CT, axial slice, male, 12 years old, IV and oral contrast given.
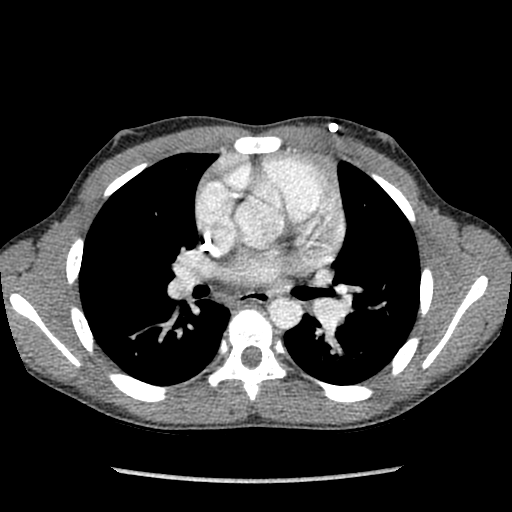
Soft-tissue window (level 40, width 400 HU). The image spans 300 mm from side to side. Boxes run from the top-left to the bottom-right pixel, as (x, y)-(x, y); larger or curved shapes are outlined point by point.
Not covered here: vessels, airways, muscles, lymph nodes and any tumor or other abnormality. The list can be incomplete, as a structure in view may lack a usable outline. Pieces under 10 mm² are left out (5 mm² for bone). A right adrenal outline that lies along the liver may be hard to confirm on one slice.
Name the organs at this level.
Right lung, heart, esophagus, spinal canal and left lung.
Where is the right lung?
Outline (179, 154) (215, 155) (199, 176) (193, 193) (193, 222) (197, 239) (192, 247) (181, 245) (169, 264) (172, 277) (165, 285) (165, 294) (174, 303) (169, 316) (125, 337) (133, 341) (148, 330) (157, 328) (159, 344) (170, 332) (179, 341) (185, 328) (177, 324) (183, 306) (197, 317) (202, 312) (198, 304) (200, 300) (214, 302) (225, 308) (229, 315) (209, 361) (182, 381) (160, 385) (129, 373) (98, 342) (82, 304) (80, 270) (88, 233) (111, 196) (145, 170) with a hole (187, 321) (196, 329) (188, 330) (184, 326); (194, 286)-(208, 297).
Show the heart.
Outline (264, 153) (300, 154) (325, 164) (335, 172) (344, 216) (343, 238) (332, 258) (302, 279) (269, 285) (219, 281) (207, 273) (202, 262) (195, 215) (196, 194) (204, 180) (219, 168) (241, 158).
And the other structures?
- Esophagus: outline (257, 290) (265, 291) (270, 294) (271, 299) (267, 304) (237, 303) (234, 301) (234, 297) (240, 293)
- Spinal canal: outline (249, 346) (258, 348) (261, 353) (261, 361) (255, 367) (246, 367) (243, 365) (241, 361) (240, 357) (242, 351)
- Left lung: outline (342, 162) (370, 178) (400, 210) (413, 233) (419, 264) (417, 309) (405, 339) (381, 368) (354, 383) (331, 383) (310, 374) (295, 361) (284, 340) (286, 333) (307, 315) (316, 323) (312, 326) (314, 339) (321, 339) (337, 361) (347, 355) (337, 335) (347, 317) (357, 310) (354, 297) (365, 289) (355, 283) (334, 280) (335, 261) (344, 246) (348, 229) (338, 177) (338, 166) with a hole (383, 299) (388, 301) (388, 315) (383, 308) (373, 312) (364, 309)
- Bones: outline (13, 294) (18, 294) (21, 296) (34, 309) (49, 332) (77, 360) (78, 364) (76, 365) (71, 362) (36, 323) (14, 309) (10, 301) (10, 297); outline (78, 241) (80, 241) (82, 244) (81, 261) (77, 274) (70, 281) (66, 274) (66, 262) (71, 248); outline (74, 310) (79, 311) (83, 315) (91, 333) (91, 348) (89, 350) (82, 344) (74, 328) (72, 321) (72, 312); outline (139, 165) (143, 165) (143, 168) (138, 173) (111, 193) (106, 193) (106, 189) (114, 180); outline (118, 374) (128, 376) (146, 384) (160, 388) (163, 392) (163, 397) (158, 401) (143, 401) (128, 395) (119, 389) (112, 380) (113, 376); outline (243, 310) (253, 310) (264, 318) (271, 330) (269, 348) (283, 371) (280, 377) (260, 381) (253, 398) (248, 395) (244, 383) (239, 379) (222, 379) (215, 384) (212, 384) (209, 379) (225, 364) (230, 355) (232, 350) (230, 324) with a hole (248, 345) (255, 345) (262, 352) (260, 364) (253, 369) (246, 368) (240, 360) (242, 350); outline (245, 137) (274, 137) (279, 140) (279, 145) (275, 150) (269, 152) (241, 153) (236, 148) (235, 144) (239, 139); outline (324, 384) (330, 384) (335, 386) (360, 386) (368, 390) (369, 395) (364, 399) (356, 401) (336, 401) (331, 399) (326, 394) (326, 391) (323, 386); outline (377, 176) (392, 185) (402, 194) (411, 207) (413, 212) (412, 218) (408, 217) (403, 212) (396, 202) (380, 185) (375, 179); outline (410, 340) (415, 340) (417, 343) (413, 355) (405, 367) (399, 372) (395, 373) (393, 370) (394, 358) (398, 351); outline (426, 271) (428, 271) (431, 275) (432, 294) (429, 307) (425, 312) (423, 312) (420, 300) (420, 283) (422, 275); outline (481, 276) (485, 277) (487, 280) (487, 284) (484, 291) (477, 299) (466, 308) (444, 345) (434, 359) (425, 367) (423, 365) (425, 359) (440, 342) (471, 287) (476, 280)
- Skin surface: outline (178, 116) (210, 116) (247, 124) (266, 124) (302, 116) (331, 116) (390, 136) (440, 196) (482, 219) (510, 241) (510, 299) (493, 342) (465, 371) (412, 409) (380, 425) (345, 432) (267, 427) (197, 431) (141, 429) (117, 421) (38, 380) (20, 355) (1, 300) (1, 244) (50, 214) (86, 164) (117, 133)